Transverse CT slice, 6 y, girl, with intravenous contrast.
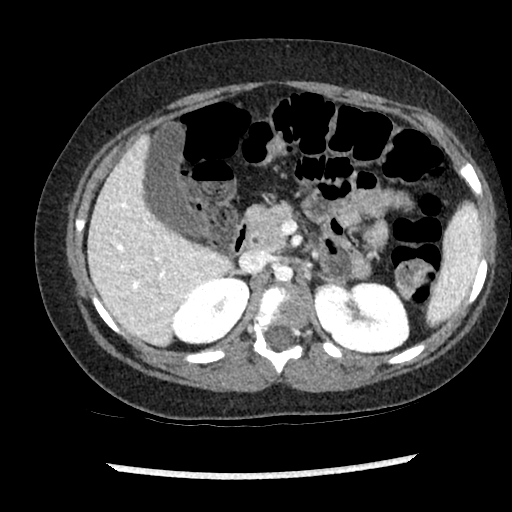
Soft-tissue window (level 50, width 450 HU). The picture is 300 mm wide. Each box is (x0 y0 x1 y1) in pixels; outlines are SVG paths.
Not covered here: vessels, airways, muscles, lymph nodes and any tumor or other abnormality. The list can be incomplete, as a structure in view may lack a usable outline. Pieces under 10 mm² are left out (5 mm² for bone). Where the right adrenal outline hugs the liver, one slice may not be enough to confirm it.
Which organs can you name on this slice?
Spinal canal, liver, gallbladder, spleen, pancreas, duodenum, small intestine, large intestine, right adrenal gland, right kidney and left kidney.
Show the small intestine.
Outline M323 154L346 156L356 167L375 173L390 187L408 190L415 201L416 212L413 215L386 213L383 216L388 233L387 246L383 254L373 261L374 273L363 281L349 284L332 281L321 270L318 252L311 244L315 226L300 205L301 190L293 176V166L299 156L317 158Z.
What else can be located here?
- Spinal canal: (263 324 296 349)
- Liver: outline M144 136L140 183L143 204L149 215L170 233L226 259L230 264L226 273L201 281L176 305L169 319L170 341L163 345L138 339L114 318L98 295L88 266L90 224L104 183L120 158Z
- Gallbladder: outline M166 122H176L183 127L177 176L189 205L206 220L208 234L205 237L186 236L171 231L146 207L142 175L147 149L156 129Z
- Spleen: outline M466 200L475 206L481 223V254L477 272L457 310L443 323L428 326L425 313L443 263L444 232L454 213Z
- Pancreas: (246 200 293 252)
- Duodenum: (232 215 248 255)
- Large intestine: outline M291 91L316 92L358 108L383 112L402 126L421 129L445 152L447 171L441 177L411 186L386 179L374 162L357 164L343 152L299 153L276 159L264 167L248 165L235 155L229 160V165L237 179V221L226 249L213 250L206 243L211 232L208 217L191 205L180 178L186 130L178 117L190 108L217 101H231L265 116Z; outline M426 192L434 193L444 203L441 213V262L427 301L422 307H414L403 299L394 284L390 259L393 242L391 228L392 221L398 216L416 218L420 215L417 208L418 200Z
- Right adrenal gland: (228 270 243 276)
- Right kidney: outline M216 278H236L247 285L249 296L242 314L226 333L213 341L194 343L179 339L174 334L171 325L174 311L195 287Z
- Left kidney: outline M362 283L384 285L394 291L401 301L407 317L408 334L398 346L379 352L350 349L338 343L320 323L314 301L319 287L335 284L349 291Z
- Bones: (76 220 83 229); outline M96 299L103 306L112 319L117 328L116 329H113L109 326L100 315L94 304V300Z; (188 350 223 363); outline M271 288L282 289L287 296L278 305L273 318L262 332L265 344L270 350L276 353L288 350L295 346H298L301 349V354L297 358H290L279 371L266 357L258 353L254 348L256 341L254 326L257 322L261 299L263 294Z; (324 343 341 357); outline M416 346H421L422 349L413 358L398 363H393L391 361L393 357Z; outline M468 164L472 167L479 181V192H476L472 188L461 173L462 168Z; outline M482 261L485 262L486 265L485 278L479 292L471 300L470 293L478 272L479 265Z
- Skin surface: outline M245 38L343 42L400 58L429 74L453 95L473 122L489 153L510 213V298L495 329L475 357L446 383L409 404L317 417L282 416L237 421L158 417L127 405L93 380L69 352L48 316L34 259L36 213L46 180L81 121L111 88L146 64L194 46Z